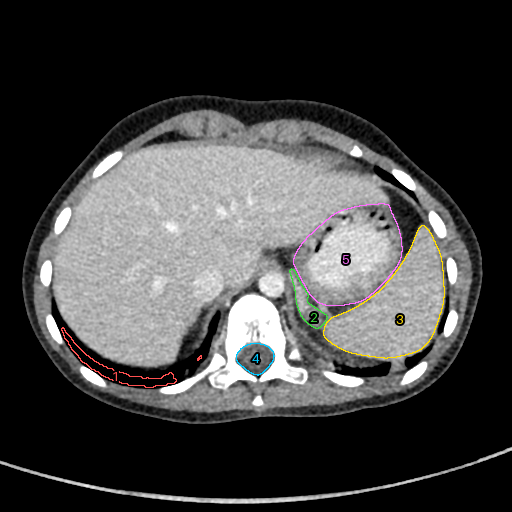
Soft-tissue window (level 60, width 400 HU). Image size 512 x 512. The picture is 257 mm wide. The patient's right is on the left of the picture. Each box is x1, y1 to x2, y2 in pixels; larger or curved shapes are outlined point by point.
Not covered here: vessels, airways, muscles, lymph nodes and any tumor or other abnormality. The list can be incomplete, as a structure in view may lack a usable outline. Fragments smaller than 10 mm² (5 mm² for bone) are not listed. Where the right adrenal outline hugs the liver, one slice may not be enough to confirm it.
Pediatric CT, axial slice, female, 9 years old, with contrast.
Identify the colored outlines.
1: right lung
2: left adrenal gland
3: spleen
4: spinal canal
5: stomach
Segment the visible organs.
[{"structure": "spinal canal", "location": ["outline [250, 343, 264, 344, 273, 351, 274, 356, 272, 362, 262, 373, 258, 375, 246, 370, 236, 360, 236, 354, 240, 348]"]},
{"structure": "right lung", "location": ["outline [62, 327, 73, 341, 87, 355, 108, 368, 112, 368, 115, 371, 126, 373, 130, 376, 141, 376, 143, 378, 160, 378, 163, 375, 171, 372, 176, 381, 174, 383, 168, 383, 166, 385, 145, 387, 143, 385, 128, 385, 126, 383, 121, 383, 109, 379, 101, 375, 97, 371, 91, 369, 80, 360, 64, 338, 61, 330]"]},
{"structure": "heart", "location": ["outline [306, 150, 320, 150, 330, 152, 343, 156, 345, 161, 341, 164, 332, 166, 301, 157, 295, 153]"]},
{"structure": "liver", "location": ["outline [168, 146, 245, 146, 279, 152, 360, 174, 382, 190, 388, 202, 342, 207, 296, 245, 264, 247, 251, 275, 240, 284, 227, 287, 215, 268, 203, 267, 191, 281, 191, 291, 199, 304, 187, 322, 175, 360, 157, 367, 121, 363, 86, 344, 65, 321, 54, 296, 54, 257, 74, 210, 98, 180, 135, 152]"]},
{"structure": "spleen", "location": ["outline [421, 225, 429, 230, 435, 241, 443, 270, 443, 304, 429, 341, 415, 352, 387, 358, 351, 353, 328, 341, 323, 335, 326, 322, 362, 303, 385, 284, 404, 259]"]},
{"structure": "stomach", "location": ["outline [378, 203, 389, 205, 399, 229, 402, 251, 397, 266, 373, 293, 361, 301, 344, 305, 317, 302, 307, 291, 293, 264, 297, 249, 334, 213]"]},
{"structure": "left adrenal gland", "location": ["outline [291, 268, 295, 271, 301, 284, 308, 294, 307, 301, 327, 316, 325, 322, 318, 328, 315, 328, 308, 324, 300, 315, 296, 304, 294, 286, 289, 272]"]},
{"structure": "bones", "location": ["x1=40 y1=260 x2=51 y2=286", "x1=46 y1=315 x2=61 y2=343", "x1=54 y1=207 x2=71 y2=234", "x1=80 y1=366 x2=105 y2=386", "x1=93 y1=152 x2=122 y2=177", "outline [245, 296, 263, 298, 274, 306, 285, 337, 285, 360, 291, 367, 305, 370, 306, 380, 303, 383, 294, 383, 275, 377, 260, 381, 261, 376, 273, 363, 275, 354, 268, 345, 251, 340, 239, 350, 235, 362, 255, 377, 254, 382, 238, 379, 226, 388, 215, 387, 209, 379, 213, 373, 210, 371, 181, 392, 167, 394, 160, 391, 201, 373, 209, 366, 216, 353, 227, 360, 225, 339, 228, 316, 233, 305]", "x1=252 y1=396 x2=262 y2=405", "x1=324 y1=371 x2=362 y2=387", "x1=350 y1=146 x2=361 y2=156", "x1=392 y1=169 x2=416 y2=189", "x1=401 y1=362 x2=427 y2=384", "x1=428 y1=211 x2=446 y2=237", "x1=444 y1=310 x2=458 y2=336", "x1=446 y1=258 x2=457 y2=283"]},
{"structure": "skin surface", "location": ["outline [185, 95, 249, 100, 301, 99, 337, 106, 379, 128, 446, 191, 477, 239, 481, 255, 481, 286, 466, 337, 440, 377, 407, 399, 339, 415, 257, 417, 192, 424, 149, 417, 107, 404, 82, 391, 59, 370, 36, 337, 24, 304, 22, 270, 32, 232, 63, 182, 115, 124, 149, 104]"]}]